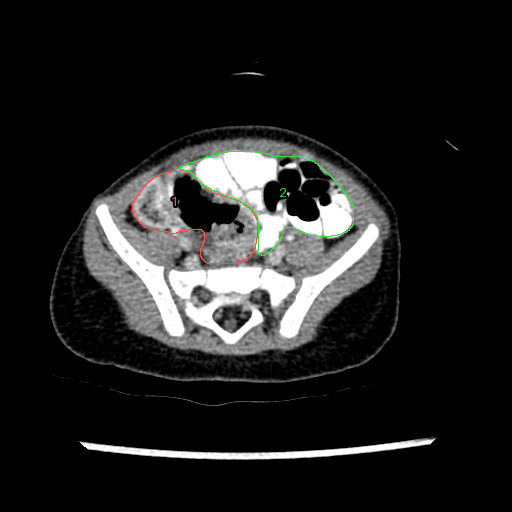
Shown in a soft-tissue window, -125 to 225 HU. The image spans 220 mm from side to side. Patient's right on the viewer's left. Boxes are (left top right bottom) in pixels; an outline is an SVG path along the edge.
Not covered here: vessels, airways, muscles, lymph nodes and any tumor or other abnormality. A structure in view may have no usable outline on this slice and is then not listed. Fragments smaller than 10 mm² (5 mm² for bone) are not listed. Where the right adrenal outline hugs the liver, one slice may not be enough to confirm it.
Axial CT, female under 2 years old, with intravenous and oral contrast.
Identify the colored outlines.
1: large intestine
2: small intestine
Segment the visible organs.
[{"structure": "large intestine", "location": ["outline M180 170L190 172L210 191L240 201L251 209L257 219V238L249 257L235 263H207L200 256L204 240L200 229L169 233L144 227L137 220L132 212V202L142 187L161 173Z"]},
{"structure": "small intestine", "location": ["outline M227 151L299 156L314 161L351 200L352 226L346 232L331 236L308 235L286 227L277 245L264 255L259 254L258 223L254 212L240 201L204 186L189 171L178 169L188 162Z"]},
{"structure": "bones", "location": ["outline M99 206L107 207L111 219L121 235L145 260L163 268V279L167 291L183 326V332L180 335L170 334L148 288L110 243L96 213Z", "outline M240 267H258L261 271L265 269L273 270L282 276L292 278L294 287L275 305L271 302L270 292L262 285L247 293H241L234 290L218 292L204 284H196L191 288L188 297H182L172 286L169 275L172 270L184 274L196 270L207 272L209 270Z", "outline M215 299L220 300L221 303L214 309L211 314V318L220 328L226 332L232 334L239 330L250 319L255 309L261 314L262 319L261 321L244 332L235 342L228 343L213 329L194 321L186 312L188 304H191L196 309H199L206 306Z", "outline M370 224H373L378 230L376 238L354 262L322 288L307 309L297 332L291 337L284 336L280 332L281 322L295 301L302 286L303 279L320 274L335 263L357 242Z"]},
{"structure": "skin surface", "location": ["outline M234 124L277 126L308 136L358 166L387 197L397 218L401 240L399 313L387 342L368 361L352 369L289 383L172 381L101 365L73 353L62 342L52 323L50 288L60 255L90 203L119 176L161 146L198 130Z"]}]